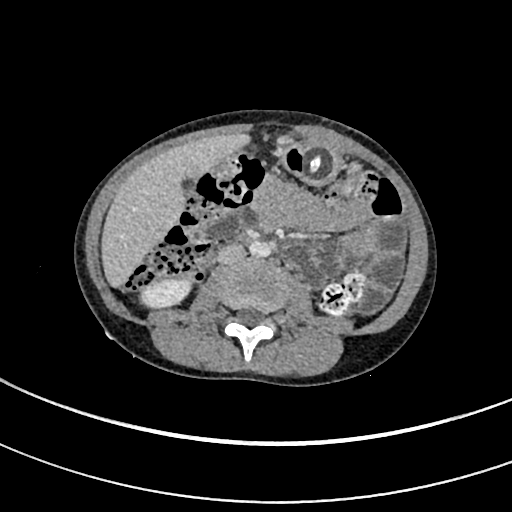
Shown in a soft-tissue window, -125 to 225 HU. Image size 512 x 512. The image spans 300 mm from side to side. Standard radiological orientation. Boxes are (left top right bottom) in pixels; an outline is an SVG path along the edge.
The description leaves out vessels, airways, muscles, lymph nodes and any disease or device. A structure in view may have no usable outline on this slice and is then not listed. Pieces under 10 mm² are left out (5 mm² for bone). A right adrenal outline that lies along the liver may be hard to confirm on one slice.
Axial CT, girl, 9 years old, contrast given.
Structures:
Liver: outline M232 132H245L249 134V140L196 176L184 175L179 180L185 198L181 215L124 280L113 287L104 272L100 244L108 208L124 180L139 166L168 150L208 136Z. Large intestine: outline M240 149L262 159L267 166L266 174L248 206L219 217L204 228L217 245L206 270L207 277L195 282L188 276H161L137 293H122V284L182 217L187 204L186 194L196 188L197 179L214 164Z; (317 273 367 315); outline M352 159L359 160L368 169L377 172L378 186L374 198L369 203L352 197L325 199L322 196L323 192L333 182L342 180L346 176L347 163Z. Right kidney: (140 278 191 309). Gallbladder at (182 178 195 190). Small intestine at outline M269 174L323 201L352 200L364 205L375 201L382 176L395 184L406 216V249L400 284L384 307L372 314L358 311L369 285V276L362 270L346 271L313 290L291 264L280 259L278 250L283 241L310 237L311 233H295L282 227L261 232L251 227L242 239L229 242L220 241L207 231V227L217 220L250 208Z. Stomach: (282 138 341 186). Bones: outline M229 323H237L248 330H252L260 325H263L271 328L273 334L268 339H260L254 346L251 352V357L247 360L245 358L244 349L240 339L237 336L228 335L225 332V328Z. The skin surface is at outline M251 109L308 112L364 133L401 167L427 212L437 257L431 298L405 343L384 362L365 373L334 383L299 387L243 379H201L171 373L142 361L115 342L98 322L80 289L74 265L76 227L86 202L103 178L131 152L163 132L205 116Z.